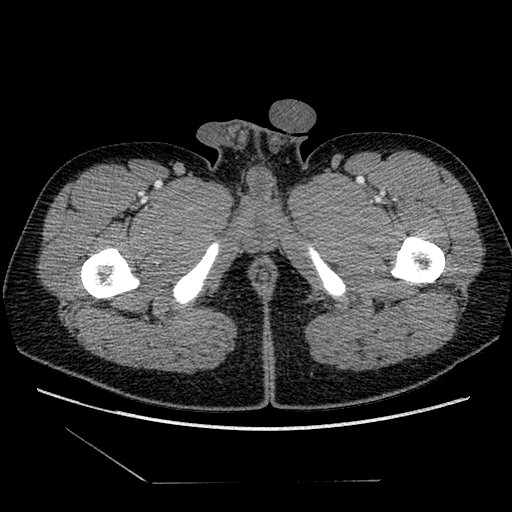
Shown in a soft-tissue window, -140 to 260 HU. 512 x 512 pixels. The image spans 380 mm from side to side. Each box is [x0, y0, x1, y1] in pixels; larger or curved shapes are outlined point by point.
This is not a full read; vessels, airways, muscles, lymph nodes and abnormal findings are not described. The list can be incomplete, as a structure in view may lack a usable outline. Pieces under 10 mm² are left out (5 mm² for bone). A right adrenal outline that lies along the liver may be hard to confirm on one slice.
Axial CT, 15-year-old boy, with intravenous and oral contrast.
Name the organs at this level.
Right proximal femur, gonad (testis) and left proximal femur.
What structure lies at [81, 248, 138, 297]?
Right proximal femur.
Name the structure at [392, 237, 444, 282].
Left proximal femur.
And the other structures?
Gonad (testis): [198, 123, 236, 145]; 4.2 cm²
Other bones: outline 213,244 217,245 217,253 205,276 200,290 194,297 186,302 183,303 179,301 174,294 174,288 177,283 197,265 208,248; outline 311,250 314,250 318,254 321,260 343,283 344,289 340,294 335,295 329,292 324,286 323,281 312,259 310,252
Skin surface: outline 285,99 298,100 313,111 314,122 303,140 306,151 345,134 394,132 435,142 467,167 511,244 510,293 499,332 490,346 425,385 374,403 325,411 284,411 268,407 246,413 179,411 140,403 50,369 21,352 2,297 2,281 40,192 62,165 94,148 126,142 161,142 209,156 211,152 194,136 202,123 242,120 264,124 271,107